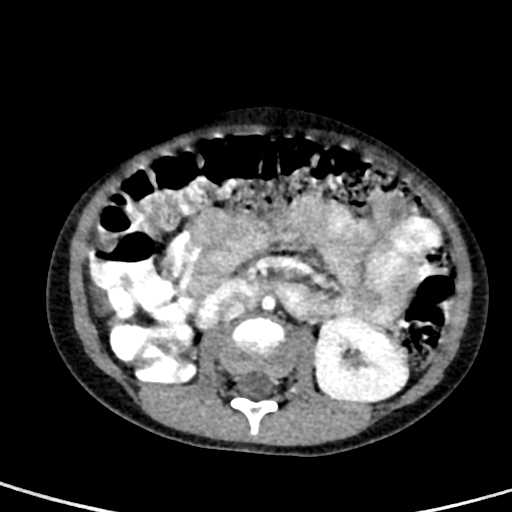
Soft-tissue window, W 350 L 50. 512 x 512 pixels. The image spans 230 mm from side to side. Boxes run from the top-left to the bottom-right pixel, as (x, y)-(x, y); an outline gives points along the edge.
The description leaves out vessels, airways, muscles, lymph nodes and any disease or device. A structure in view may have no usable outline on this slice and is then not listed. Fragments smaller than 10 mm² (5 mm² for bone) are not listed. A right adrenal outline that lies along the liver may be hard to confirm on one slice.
Axial CT image, female, 5 years old, contrast given.
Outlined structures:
Large intestine: outline (238, 131) (299, 134) (345, 145) (409, 183) (421, 196) (422, 207) (414, 207) (399, 193) (375, 190) (368, 198) (370, 211) (355, 216) (333, 196) (310, 187) (278, 208) (242, 211) (216, 202) (183, 220) (162, 239) (155, 268) (162, 279) (173, 285) (177, 298) (188, 297) (195, 301) (191, 315) (196, 344) (195, 373) (189, 381) (177, 383) (138, 378) (112, 350) (108, 331) (96, 314) (89, 292) (88, 249) (100, 210) (120, 180) (148, 160) (209, 135); outline (444, 244) (453, 251) (457, 269) (449, 322) (432, 360) (424, 369) (414, 371) (406, 354) (390, 338) (390, 332) (418, 283) (424, 253); 73.0 cm². The small intestine is at outline (312, 189) (339, 203) (356, 219) (365, 218) (372, 212) (370, 197) (373, 193) (398, 195) (420, 215) (438, 224) (442, 242) (422, 252) (421, 268) (413, 289) (387, 332) (355, 314) (318, 323) (293, 317) (275, 295) (277, 280) (301, 284) (329, 295) (341, 292) (340, 285) (330, 274) (296, 251) (279, 247) (260, 251) (215, 285) (197, 305) (192, 295) (178, 297) (174, 283) (161, 275) (160, 261) (169, 243) (191, 218) (208, 208) (228, 208) (244, 214) (275, 211) (285, 208); 44.8 cm². Duodenum at outline (230, 278) (246, 281) (268, 279) (275, 283) (275, 289) (272, 292) (248, 301) (239, 298) (232, 299) (221, 313) (220, 324) (217, 330) (208, 332) (200, 329) (194, 323) (196, 310) (217, 286); 4.0 cm². Left kidney: outline (347, 316) (358, 318) (371, 326) (405, 356) (408, 378) (393, 395) (372, 402) (340, 400) (319, 387) (314, 356) (322, 326) (328, 320); 12.7 cm². Bones: outline (235, 398) (245, 398) (252, 402) (271, 400) (276, 403) (277, 408) (274, 411) (266, 412) (259, 420) (256, 433) (252, 433) (250, 422) (247, 416) (241, 410) (233, 407) (231, 404) (232, 400); (234, 318)-(283, 351). The skin surface is at outline (256, 105) (288, 106) (329, 116) (392, 146) (427, 173) (452, 198) (471, 226) (485, 261) (487, 318) (479, 349) (462, 380) (441, 403) (408, 427) (347, 451) (309, 457) (273, 456) (201, 448) (152, 433) (111, 411) (88, 393) (62, 360) (50, 332) (46, 282) (52, 251) (69, 212) (88, 186) (127, 154) (172, 129) (210, 114).